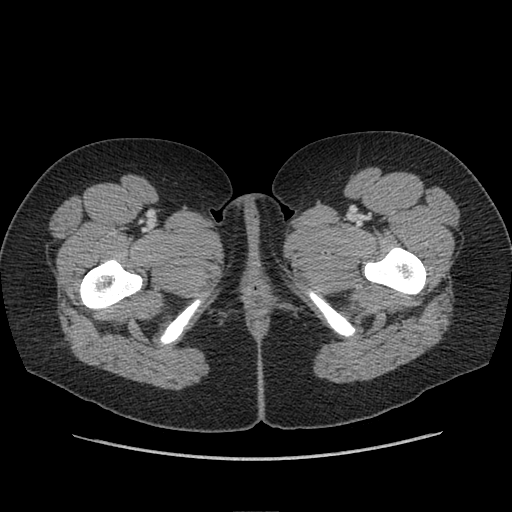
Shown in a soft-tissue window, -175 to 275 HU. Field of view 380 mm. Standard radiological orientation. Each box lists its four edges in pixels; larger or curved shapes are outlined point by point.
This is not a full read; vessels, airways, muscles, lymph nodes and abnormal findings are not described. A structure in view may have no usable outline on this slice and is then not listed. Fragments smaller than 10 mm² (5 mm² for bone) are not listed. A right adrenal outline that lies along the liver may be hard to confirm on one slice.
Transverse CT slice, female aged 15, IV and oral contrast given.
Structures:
Upper right femur at left=81, top=260, right=141, bottom=307; area 10.7 cm². The upper left femur is at left=365, top=248, right=426, bottom=294; area 10.5 cm². Remaining bones: outline (196, 300) (199, 300) (199, 304) (189, 317) (187, 323) (183, 327) (180, 334) (170, 342) (163, 342) (161, 340) (161, 337) (165, 333) (168, 326); outline (311, 293) (317, 295) (332, 309) (342, 316) (354, 329) (353, 332) (347, 336) (336, 331) (329, 324) (322, 311) (312, 299) (310, 295). Body surface (skin): outline (376, 130) (420, 136) (453, 154) (484, 188) (510, 232) (510, 293) (493, 349) (480, 367) (429, 389) (400, 407) (353, 423) (316, 429) (285, 429) (262, 423) (241, 431) (200, 433) (165, 429) (128, 419) (73, 395) (37, 376) (26, 366) (1, 293) (1, 239) (32, 186) (64, 155) (102, 140) (168, 140) (202, 152) (222, 169) (237, 193) (250, 194) (267, 191) (284, 163) (308, 144) (331, 136).